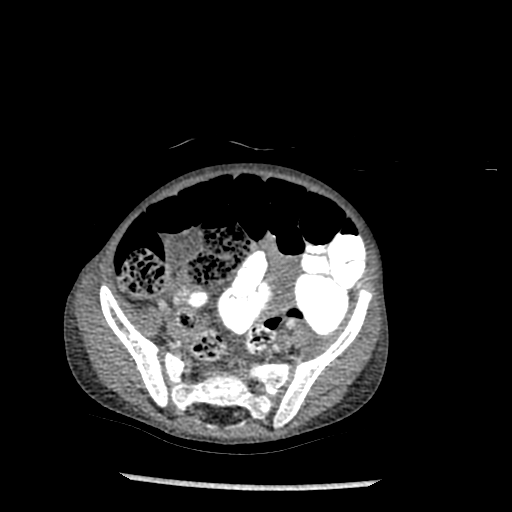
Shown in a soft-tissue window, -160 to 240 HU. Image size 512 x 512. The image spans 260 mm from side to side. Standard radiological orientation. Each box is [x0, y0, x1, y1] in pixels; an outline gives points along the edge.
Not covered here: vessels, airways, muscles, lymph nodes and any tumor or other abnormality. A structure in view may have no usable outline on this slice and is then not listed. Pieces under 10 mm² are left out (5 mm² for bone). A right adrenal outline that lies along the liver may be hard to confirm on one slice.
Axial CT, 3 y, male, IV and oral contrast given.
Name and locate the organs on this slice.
The large intestine is at outline 240,173 257,174 264,180 268,177 286,179 325,196 344,209 358,232 355,235 337,233 326,244 305,242 303,251 293,256 279,254 271,237 265,234 253,245 206,312 207,322 225,343 229,354 218,366 198,366 186,355 175,333 181,272 195,257 194,239 162,246 166,265 165,286 149,297 137,296 121,288 114,277 112,261 120,236 144,207 198,182 218,176 235,179; outline 292,306 296,306 301,310 303,318 287,318 281,324 275,339 265,350 259,353 249,353 246,350 245,340 250,327 256,321 270,316 282,314; 55.9 cm². Small intestine: outline 339,234 360,237 365,250 365,264 359,279 346,291 345,312 330,332 316,332 297,304 279,313 257,318 243,333 234,333 223,324 217,310 218,297 257,243 267,236 279,256 294,258 300,256 307,245 327,246; 24.7 cm². The bones are at outline 103,286 108,288 118,307 134,329 157,348 155,354 167,392 165,405 160,405 152,397 145,386 133,356 106,321 100,301 100,290; [165, 354, 183, 382]; outline 218,376 221,378 236,378 239,380 245,387 245,390 253,397 253,406 259,403 256,401 257,398 264,396 269,401 270,405 263,418 255,417 246,406 236,403 221,405 195,400 182,409 178,407 172,399 172,389 174,387 181,384 187,391 193,391 195,389 193,386; outline 266,364 285,364 288,367 287,379 277,387 277,391 272,394 267,391 266,384 257,376 252,375 251,373 251,371 254,368; outline 362,290 369,292 371,296 363,322 355,337 324,367 310,386 295,414 283,424 279,426 274,425 274,418 280,408 283,397 294,379 297,366 320,356 338,341 346,330 360,299. Skin surface at outline 252,165 282,168 317,182 359,219 375,240 382,265 388,343 383,375 374,393 355,412 331,425 280,441 246,445 218,445 181,439 104,407 79,385 65,351 64,312 80,272 158,193 173,182 203,170.